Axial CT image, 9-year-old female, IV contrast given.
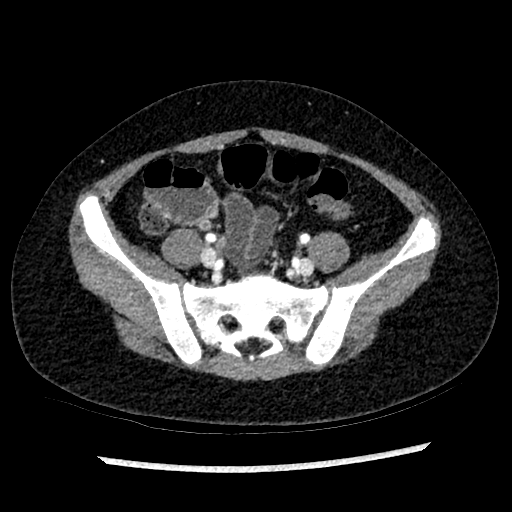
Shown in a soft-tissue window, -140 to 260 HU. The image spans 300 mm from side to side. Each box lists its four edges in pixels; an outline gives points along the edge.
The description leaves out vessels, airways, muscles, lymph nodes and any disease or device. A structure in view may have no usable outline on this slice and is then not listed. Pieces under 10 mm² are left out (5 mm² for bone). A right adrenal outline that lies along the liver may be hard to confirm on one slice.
Structures:
Small bowel: outline (229, 193) (242, 195) (255, 207) (267, 206) (274, 210) (278, 217) (263, 258) (258, 265) (251, 269) (240, 270) (236, 268) (224, 252) (226, 221) (223, 199)
Large bowel: outline (160, 157) (166, 157) (179, 166) (199, 169) (215, 191) (218, 205) (211, 216) (196, 225) (172, 223) (163, 233) (150, 235) (141, 228) (139, 220) (139, 212) (145, 203) (142, 172) (147, 164); outline (243, 142) (258, 143) (270, 153) (278, 148) (293, 154) (313, 152) (320, 157) (322, 164) (340, 169) (350, 182) (347, 195) (351, 205) (349, 216) (344, 220) (334, 220) (325, 212) (316, 212) (305, 198) (304, 183) (289, 186) (264, 177) (247, 190) (227, 185) (217, 170) (217, 153) (227, 146)
Bone: outline (89, 196) (97, 198) (107, 226) (125, 256) (152, 279) (177, 284) (182, 299) (186, 283) (216, 288) (248, 277) (269, 276) (301, 289) (324, 286) (328, 293) (327, 301) (313, 316) (306, 334) (298, 341) (289, 339) (285, 320) (274, 315) (264, 328) (278, 339) (282, 349) (262, 357) (261, 354) (273, 343) (257, 335) (233, 344) (240, 354) (238, 356) (224, 351) (220, 341) (206, 342) (183, 300) (185, 318) (201, 351) (198, 360) (187, 363) (168, 341) (152, 297) (143, 283) (119, 260) (101, 251) (87, 234) (79, 207) with a hole (226, 313) (239, 321) (242, 325) (240, 331) (227, 335) (220, 329) (217, 320); outline (421, 218) (427, 219) (435, 232) (434, 246) (392, 266) (361, 294) (351, 311) (339, 347) (326, 362) (316, 364) (307, 358) (306, 349) (330, 303) (332, 289) (364, 282) (386, 266) (399, 253)
Body surface (skin): outline (231, 80) (292, 82) (345, 98) (375, 115) (413, 144) (460, 191) (491, 247) (499, 296) (495, 320) (484, 346) (456, 378) (416, 399) (362, 417) (315, 425) (236, 427) (142, 417) (101, 407) (60, 389) (29, 363) (14, 327) (10, 294) (12, 267) (20, 238) (51, 183) (84, 149) (147, 105) (194, 86)